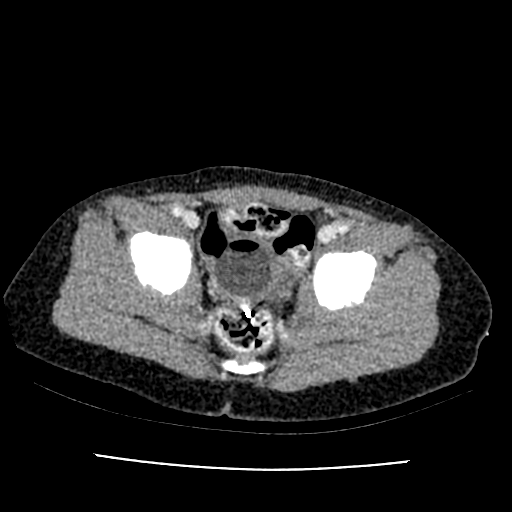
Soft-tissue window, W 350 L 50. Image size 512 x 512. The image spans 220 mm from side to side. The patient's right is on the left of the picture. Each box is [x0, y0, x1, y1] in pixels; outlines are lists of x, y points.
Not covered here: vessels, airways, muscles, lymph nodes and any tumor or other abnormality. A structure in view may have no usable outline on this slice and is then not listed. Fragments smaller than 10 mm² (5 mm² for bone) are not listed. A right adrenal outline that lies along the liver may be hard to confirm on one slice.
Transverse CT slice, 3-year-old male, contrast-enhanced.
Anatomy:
Small intestine: [196, 208, 231, 267]; outline 297,214 309,215 316,224 315,246 308,270 296,286 290,299 279,302 263,302 262,299 271,284 273,276 272,256 267,243 285,232 289,228 290,219
Large intestine: [224, 201, 292, 241]; [314, 211, 326, 222]
Urinary bladder: outline 239,237 252,238 261,242 266,248 271,261 271,276 268,285 260,293 248,298 240,298 226,293 217,285 212,274 213,264 225,253 228,243
Rectum: outline 224,304 259,304 271,311 274,317 274,338 264,355 256,358 237,358 224,353 218,347 213,334 213,321 217,309
Bones: outline 144,231 179,238 189,246 191,254 190,271 185,283 170,294 163,294 149,284 144,286 135,273 130,240 135,234; [223, 361, 264, 373]; outline 356,251 370,254 376,262 373,279 370,287 365,292 363,300 358,304 352,302 349,306 344,305 333,310 321,305 316,297 313,284 313,277 319,259 328,253 351,253
Skin surface: outline 214,166 254,167 329,180 392,204 433,230 471,266 489,298 489,326 469,371 444,389 383,411 325,422 275,424 203,417 166,409 113,385 51,365 22,348 4,307 4,293 39,239 61,214 88,196 113,186